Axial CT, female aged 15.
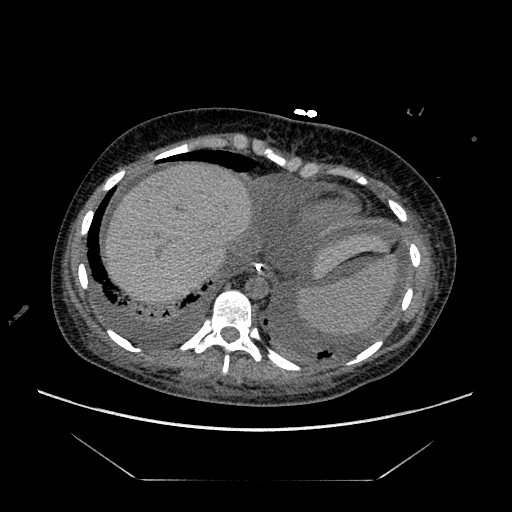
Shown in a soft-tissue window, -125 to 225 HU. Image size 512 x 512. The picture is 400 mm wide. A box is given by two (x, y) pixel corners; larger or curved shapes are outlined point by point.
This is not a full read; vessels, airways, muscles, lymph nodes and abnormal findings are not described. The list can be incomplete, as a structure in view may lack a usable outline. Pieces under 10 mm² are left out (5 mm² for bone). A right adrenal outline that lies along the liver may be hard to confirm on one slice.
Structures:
Right lung at outline (108, 195) (109, 199) (101, 217) (99, 231) (97, 235) (97, 242) (99, 246) (99, 260) (105, 270) (106, 275) (102, 279) (98, 280) (93, 276) (92, 269) (88, 261) (88, 232) (98, 207); outline (197, 150) (222, 150) (234, 154) (240, 154) (253, 160) (255, 162) (255, 165) (254, 167) (246, 171) (237, 171) (231, 167) (226, 167) (218, 163) (212, 163) (209, 161) (170, 159) (176, 155) (185, 154) (187, 152) (194, 152). The liver is at outline (180, 164) (205, 164) (233, 174) (247, 195) (249, 218) (231, 242) (223, 261) (209, 277) (181, 299) (157, 304) (132, 295) (116, 282) (107, 259) (106, 237) (118, 206) (131, 190) (154, 174); outline (360, 235) (376, 236) (383, 240) (387, 244) (384, 252) (380, 253) (373, 251) (361, 251) (354, 253) (326, 273) (321, 273) (316, 268) (314, 258) (316, 253) (337, 240). The vertebral canal is at (221, 327)-(238, 341). Esophagus at (251, 258)-(268, 274). Spleen: outline (388, 255) (396, 260) (393, 286) (379, 315) (368, 327) (355, 333) (333, 333) (315, 327) (305, 318) (299, 305) (300, 293) (304, 288) (347, 277) (378, 258). Heart: (302, 199)-(362, 223). Bone at (78, 265)-(87, 287); (82, 212)-(92, 233); (105, 172)-(123, 189); outline (109, 331) (112, 331) (125, 339) (134, 348) (136, 348) (137, 351) (131, 351) (118, 344) (111, 338) (108, 333); outline (183, 145) (185, 145) (187, 148) (185, 151) (174, 153) (165, 157) (158, 157) (163, 152) (172, 150); outline (225, 292) (238, 292) (249, 303) (248, 329) (250, 332) (254, 329) (257, 331) (257, 336) (250, 336) (249, 339) (259, 353) (260, 358) (258, 360) (246, 350) (228, 349) (216, 343) (209, 345) (202, 351) (197, 351) (193, 347) (182, 348) (200, 330) (206, 321) (212, 319) (216, 300) with a hole (226, 325) (232, 325) (240, 332) (240, 336) (231, 343) (224, 341) (220, 335) (220, 330); (223, 357)-(229, 371); (266, 150)-(284, 164); outline (270, 352) (276, 353) (294, 364) (297, 368) (285, 369) (280, 367) (272, 361) (270, 358); outline (376, 342) (380, 342) (380, 345) (372, 354) (360, 361) (351, 363) (359, 354); (359, 178)-(365, 183); outline (390, 202) (394, 202) (404, 211) (405, 219) (402, 220) (396, 215) (390, 206); (402, 290)-(411, 309); (410, 245)-(419, 265). Body surface (skin): outline (196, 108) (239, 108) (279, 116) (308, 114) (385, 146) (430, 185) (451, 225) (455, 273) (445, 304) (431, 330) (401, 366) (385, 377) (327, 401) (283, 407) (248, 407) (196, 401) (155, 391) (87, 361) (68, 344) (54, 315) (50, 280) (58, 234) (78, 187) (104, 150) (123, 133) (152, 118).